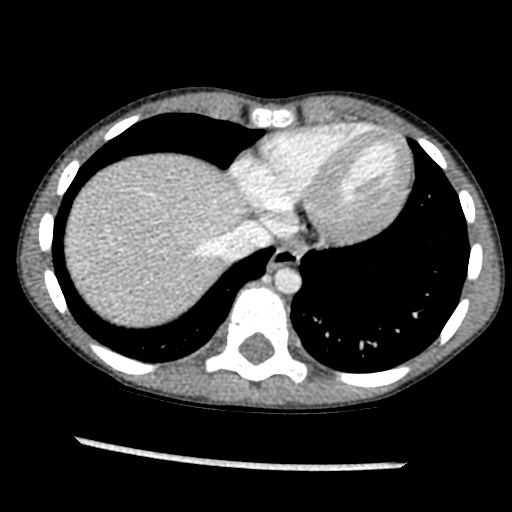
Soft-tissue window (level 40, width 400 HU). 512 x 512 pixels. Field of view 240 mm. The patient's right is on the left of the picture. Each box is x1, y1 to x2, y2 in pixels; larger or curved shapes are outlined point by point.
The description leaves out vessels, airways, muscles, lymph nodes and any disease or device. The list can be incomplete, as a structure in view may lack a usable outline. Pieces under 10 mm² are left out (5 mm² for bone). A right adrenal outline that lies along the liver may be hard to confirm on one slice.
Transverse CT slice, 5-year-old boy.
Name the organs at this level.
Vertebral canal, right lung, left lung, heart, esophagus and liver.
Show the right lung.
Outline [167, 111, 200, 112, 259, 128, 264, 133, 255, 145, 239, 154, 224, 169, 191, 157, 151, 154, 120, 161, 96, 174, 77, 196, 65, 235, 67, 266, 84, 298, 99, 314, 117, 324, 155, 325, 188, 308, 232, 263, 262, 248, 272, 248, 273, 254, 264, 274, 239, 291, 227, 318, 202, 347, 180, 359, 151, 363, 117, 353, 80, 328, 68, 309, 54, 273, 51, 246, 58, 205, 83, 162, 99, 146, 136, 122].
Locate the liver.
Outline [153, 154, 187, 156, 220, 168, 248, 212, 253, 233, 241, 258, 224, 269, 182, 313, 158, 324, 127, 326, 100, 315, 81, 294, 66, 264, 65, 235, 74, 202, 92, 178, 120, 161].
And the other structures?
Vertebral canal: outline [253, 334, 261, 334, 265, 336, 271, 342, 272, 345, 271, 355, 266, 360, 259, 363, 252, 363, 248, 361, 244, 357, 241, 349, 242, 342, 247, 337]
Left lung: outline [412, 140, 441, 169, 457, 195, 465, 219, 469, 257, 459, 298, 438, 335, 413, 357, 379, 371, 336, 369, 308, 352, 292, 324, 292, 300, 303, 281, 300, 263, 312, 250, 338, 250, 362, 244, 395, 220, 415, 179, 414, 158, 409, 144]
Heart: outline [340, 122, 369, 122, 398, 132, 409, 148, 413, 163, 409, 190, 393, 218, 363, 239, 326, 246, 282, 244, 266, 229, 240, 188, 235, 176, 236, 161, 246, 148, 277, 130]
Esophagus: outline [284, 248, 289, 248, 295, 251, 297, 256, 296, 261, 293, 264, 281, 266, 274, 271, 269, 270, 267, 266, 274, 254, 277, 251]
Bone: x1=39 y1=213 x2=53 y2=250; outline [47, 270, 49, 270, 55, 277, 65, 301, 65, 309, 62, 312, 55, 306, 46, 287, 44, 277, 45, 272]; x1=57 y1=161 x2=78 y2=194; outline [92, 346, 98, 346, 130, 360, 152, 366, 152, 369, 142, 374, 130, 374, 123, 372, 112, 367, 104, 361, 93, 350]; x1=105 y1=116 x2=137 y2=139; outline [252, 288, 265, 288, 281, 301, 285, 312, 287, 351, 293, 360, 303, 364, 306, 369, 301, 381, 296, 382, 282, 373, 253, 380, 242, 377, 234, 370, 207, 369, 206, 362, 221, 354, 226, 348, 228, 328, 238, 298, 242, 292] with a hole [256, 331, 271, 341, 275, 352, 263, 363, 253, 365, 237, 348, 246, 337]; outline [258, 108, 268, 110, 272, 113, 278, 110, 285, 110, 290, 117, 290, 121, 288, 124, 282, 127, 275, 126, 271, 122, 268, 125, 259, 125, 252, 117, 253, 112]; outline [401, 367, 405, 367, 408, 370, 400, 378, 385, 385, 373, 387, 356, 386, 346, 383, 341, 379, 342, 374, 369, 374, 384, 372]; x1=419 y1=139 x2=446 y2=168; outline [463, 300, 468, 301, 468, 307, 465, 315, 453, 334, 442, 343, 442, 330, 458, 305]; x1=459 y1=190 x2=474 y2=222; x1=468 y1=244 x2=482 y2=278
Body surface (skin): outline [187, 87, 224, 88, 264, 97, 332, 90, 358, 92, 392, 102, 429, 124, 451, 144, 471, 171, 499, 235, 506, 283, 499, 307, 487, 327, 439, 368, 394, 395, 336, 410, 305, 413, 243, 407, 198, 407, 159, 399, 123, 385, 79, 356, 41, 318, 20, 283, 16, 255, 27, 208, 53, 163, 86, 130, 139, 99]